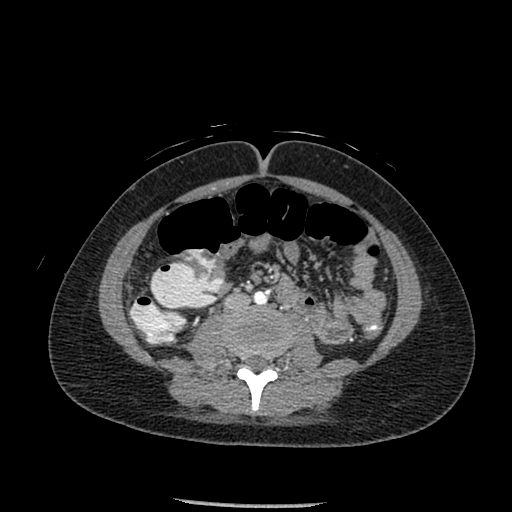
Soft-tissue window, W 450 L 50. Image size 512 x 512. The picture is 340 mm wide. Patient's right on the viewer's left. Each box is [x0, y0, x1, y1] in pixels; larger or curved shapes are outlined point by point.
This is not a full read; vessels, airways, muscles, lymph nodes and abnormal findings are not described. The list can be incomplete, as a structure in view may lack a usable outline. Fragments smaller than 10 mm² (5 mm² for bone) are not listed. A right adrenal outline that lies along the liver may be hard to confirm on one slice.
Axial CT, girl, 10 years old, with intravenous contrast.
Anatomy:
Small intestine: outline 240,240 243,240 241,247 231,257 228,259 224,259 222,251 223,249; outline 250,182 279,185 283,201 289,207 303,207 325,200 346,206 361,216 375,231 375,239 365,245 364,252 377,262 372,286 385,295 382,312 361,322 348,315 353,332 343,342 330,344 317,338 302,313 276,300 273,289 284,275 325,306 339,293 356,296 358,292 349,282 354,250 326,240 310,241 301,236 296,240 299,262 295,265 286,258 278,239 270,240 263,251 249,249 236,219 232,195 238,186; [250, 272, 261, 285]
Large intestine: outline 216,195 224,196 229,202 241,233 238,239 220,249 225,268 223,291 209,306 180,312 187,327 176,336 174,343 151,346 139,336 129,311 139,294 150,293 150,278 154,271 172,258 156,241 156,223 175,206; outline 284,189 292,189 303,194 307,198 308,204 290,205 284,195; outline 374,317 381,318 383,323 383,329 376,338 370,341 364,337 362,327 365,322; [366, 243, 381, 257]
Skeleton: outline 243,367 248,369 256,376 268,369 273,370 277,374 277,377 275,379 267,382 263,387 260,395 258,408 255,410 252,409 252,396 249,386 246,381 241,379 237,374 238,370
Outer skin contour: outline 291,138 328,144 376,171 412,205 442,247 467,298 475,334 471,373 454,405 429,426 388,441 351,447 266,447 219,445 146,433 95,415 73,401 59,385 50,363 50,317 66,271 110,206 149,170 197,146 241,140 260,150 267,150